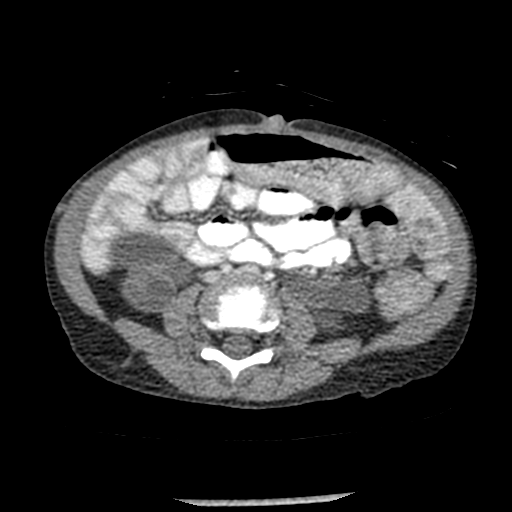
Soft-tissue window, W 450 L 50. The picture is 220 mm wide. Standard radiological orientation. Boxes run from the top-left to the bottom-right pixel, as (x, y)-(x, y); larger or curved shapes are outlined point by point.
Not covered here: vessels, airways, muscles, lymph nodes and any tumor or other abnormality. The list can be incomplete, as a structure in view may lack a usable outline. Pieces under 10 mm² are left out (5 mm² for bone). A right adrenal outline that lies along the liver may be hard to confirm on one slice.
Axial CT, boy, 2 years old, IV and oral contrast given.
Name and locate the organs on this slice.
- Small bowel: outline (200, 134) (209, 137) (222, 150) (230, 173) (240, 183) (251, 187) (286, 186) (324, 204) (369, 206) (402, 190) (409, 178) (431, 199) (447, 225) (452, 259) (446, 279) (436, 283) (424, 271) (417, 255) (405, 263) (388, 265) (377, 271) (369, 269) (355, 256) (335, 266) (305, 265) (291, 271) (251, 262) (234, 264) (228, 261) (201, 268) (161, 236) (136, 229) (122, 231) (115, 237) (111, 264) (106, 273) (97, 276) (87, 270) (79, 257) (80, 240) (88, 209) (105, 182) (137, 156)
- Large bowel: outline (226, 131) (305, 134) (326, 144) (390, 162) (403, 173) (405, 182) (394, 193) (364, 205) (319, 201) (280, 183) (246, 184) (235, 177) (224, 150) (212, 139) (213, 135); outline (395, 266) (406, 266) (426, 276) (435, 286) (436, 294) (425, 308) (408, 317) (388, 323) (382, 321) (378, 315) (374, 286) (381, 272)
- Bone: outline (204, 348) (216, 349) (233, 360) (244, 359) (265, 349) (271, 349) (272, 355) (269, 361) (265, 363) (255, 363) (245, 367) (238, 372) (235, 378) (232, 378) (230, 371) (221, 363) (214, 359) (205, 359) (202, 357) (201, 352); (204, 286)-(278, 331)
- Body surface (skin): outline (220, 108) (249, 110) (287, 120) (324, 121) (363, 132) (397, 148) (444, 184) (467, 219) (477, 260) (471, 320) (461, 345) (446, 365) (427, 377) (376, 395) (250, 409) (143, 393) (109, 381) (81, 362) (66, 337) (46, 284) (44, 244) (56, 206) (84, 173) (124, 144) (173, 120)